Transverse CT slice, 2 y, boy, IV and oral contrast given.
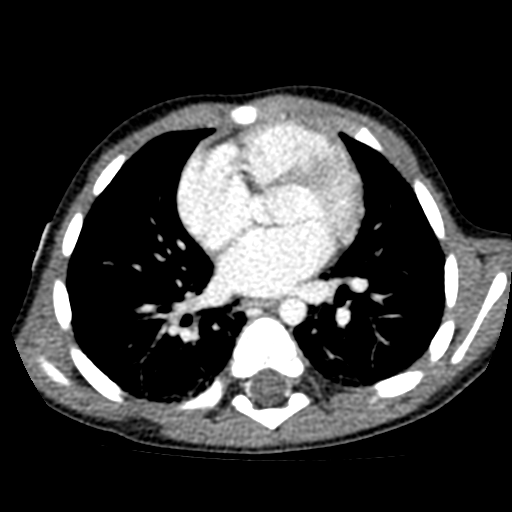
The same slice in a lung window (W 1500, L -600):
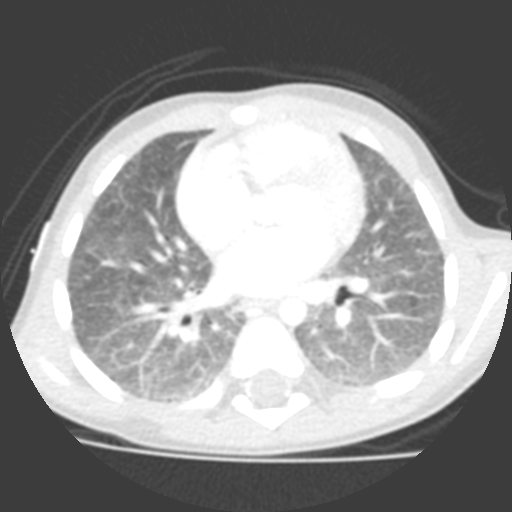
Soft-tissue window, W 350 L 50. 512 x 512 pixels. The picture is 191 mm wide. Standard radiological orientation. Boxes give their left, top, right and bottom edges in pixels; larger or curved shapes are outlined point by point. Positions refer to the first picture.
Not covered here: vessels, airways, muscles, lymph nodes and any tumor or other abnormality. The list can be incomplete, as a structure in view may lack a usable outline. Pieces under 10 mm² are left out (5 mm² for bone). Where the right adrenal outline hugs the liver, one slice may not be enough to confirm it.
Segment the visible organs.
- Right lung: outline (197, 130) (209, 132) (197, 141) (181, 166) (175, 186) (175, 212) (187, 235) (211, 265) (209, 276) (201, 287) (197, 287) (193, 280) (186, 284) (175, 277) (172, 281) (182, 291) (179, 298) (142, 301) (131, 308) (136, 316) (135, 323) (157, 320) (159, 324) (148, 343) (138, 350) (139, 356) (130, 363) (137, 367) (135, 381) (120, 382) (96, 363) (76, 337) (68, 290) (72, 256) (94, 204) (124, 165) (156, 138) (172, 132) with a hole (156, 229) (173, 251) (165, 263) (158, 262) (151, 254) (153, 250) (165, 254) (155, 238) with a hole (176, 236) (188, 247) (182, 257) (173, 241); left=200, top=314, right=211, bottom=332; 27.3 cm²
- Heart: outline (290, 119) (306, 122) (345, 151) (360, 180) (361, 219) (343, 251) (303, 282) (275, 296) (246, 295) (228, 286) (207, 251) (185, 228) (177, 208) (178, 188) (187, 161) (207, 137) (236, 126); 34.6 cm²
- Esophagus: left=244, top=298, right=279, bottom=316
- Spinal canal: outline (267, 368) (274, 369) (280, 372) (286, 378) (288, 383) (288, 393) (286, 398) (282, 402) (272, 406) (257, 404) (251, 399) (248, 393) (248, 383) (252, 375) (259, 370)
- Left lung: left=295, top=326, right=315, bottom=349; outline (344, 136) (378, 153) (407, 184) (443, 256) (443, 301) (439, 321) (427, 345) (416, 356) (403, 358) (391, 350) (389, 357) (383, 359) (376, 353) (375, 345) (368, 350) (361, 346) (350, 328) (359, 295) (383, 306) (392, 294) (375, 290) (366, 276) (342, 271) (338, 266) (358, 236) (367, 212) (366, 182) with a hole (387, 312) (401, 315) (400, 318) (376, 320) (378, 330) (390, 342) (390, 347) (376, 342) (367, 320) (368, 315); 19.4 cm²
- Bones: left=42, top=362, right=67, bottom=383; left=53, top=281, right=71, bottom=328; left=62, top=213, right=81, bottom=255; outline (72, 349) (79, 350) (117, 386) (119, 389) (119, 401) (106, 397) (86, 379) (78, 369) (72, 358); left=93, top=155, right=124, bottom=194; left=183, top=381, right=221, bottom=408; left=232, top=106, right=256, bottom=123; outline (260, 318) (275, 320) (287, 332) (295, 346) (296, 357) (302, 364) (302, 370) (296, 376) (288, 376) (268, 366) (245, 377) (236, 376) (232, 373) (234, 351) (242, 334) (249, 325); outline (295, 393) (303, 394) (308, 400) (307, 404) (273, 428) (264, 425) (240, 411) (232, 403) (235, 397) (242, 395) (247, 398) (252, 408) (255, 410) (262, 410) (268, 408) (281, 409) (285, 408) (288, 405) (290, 397); left=355, top=128, right=380, bottom=149; outline (413, 371) (420, 372) (422, 376) (411, 389) (390, 397) (381, 396) (378, 393) (378, 390) (375, 387) (378, 383) (394, 376); left=415, top=181, right=443, bottom=237; left=430, top=321, right=454, bottom=361; left=445, top=255, right=458, bottom=307; outline (501, 272) (506, 277) (506, 283) (501, 294) (487, 311) (461, 359) (454, 363) (452, 361) (454, 354) (463, 343) (473, 327) (495, 277)
- Skin surface: outline (287, 85) (336, 88) (362, 96) (388, 110) (421, 141) (459, 207) (477, 223) (510, 233) (511, 272) (506, 305) (510, 304) (510, 309) (481, 372) (450, 401) (411, 423) (346, 445) (280, 454) (228, 455) (151, 447) (94, 429) (55, 409) (39, 391) (22, 359) (16, 342) (15, 324) (40, 238) (86, 157) (123, 121) (160, 102) (195, 94) (244, 92)